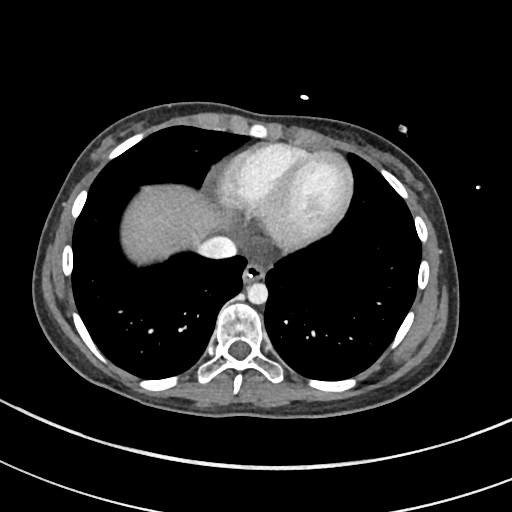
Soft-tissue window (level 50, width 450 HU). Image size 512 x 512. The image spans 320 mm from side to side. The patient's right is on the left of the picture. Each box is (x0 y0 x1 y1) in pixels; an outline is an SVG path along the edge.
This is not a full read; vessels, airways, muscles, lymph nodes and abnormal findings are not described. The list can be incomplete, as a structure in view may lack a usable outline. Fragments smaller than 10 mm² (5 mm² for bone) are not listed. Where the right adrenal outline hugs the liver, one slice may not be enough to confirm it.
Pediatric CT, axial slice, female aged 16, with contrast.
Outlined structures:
The vertebral canal is at (230 341 249 359). The right lung is at outline M173 126L235 134L241 136L243 142L213 162L198 186L183 181L138 185L117 221L119 252L137 270L158 266L189 252L210 260L239 256L243 260V269L241 288L219 308L213 330L197 360L180 373L148 379L117 365L92 338L74 298L72 238L90 187L106 165L151 134Z with a hole M184 323L188 328L183 332H178L177 329Z. Left lung at outline M351 154L372 166L405 203L421 244L417 285L411 305L393 338L369 366L344 379H314L292 368L270 339L264 322L269 295L266 275L284 258L331 235L346 217L354 195V173L348 158Z. Heart at outline M265 140L332 150L346 162L352 176L349 203L332 229L324 236L287 252H281L268 237L216 203L203 190V183L217 162Z. Esophagus at (242 263 265 284). Right breast at outline M145 118H150L152 121L145 129L116 144L93 163L89 162L88 157L91 150L104 135L119 126Z. The left breast is at outline M362 141L379 146L391 152L406 163L427 186L432 196L431 201L425 203L418 194L397 174L361 149L357 144Z. Liver: outline M153 185H181L198 191L231 217L230 230L210 233L195 246L172 251L157 259L143 262L132 260L122 247V219L135 196Z. Bone: (62 246 72 274); (72 191 86 217); outline M74 314H76L81 320L96 350L104 361L101 360L82 339L74 323Z; outline M139 134L141 135V138L134 144L114 157L111 158L109 156L112 151L120 144Z; (140 377 176 390); outline M236 304H244L257 314L262 333L259 351L266 359L281 369L282 379L280 381L274 383L253 367L239 370L228 367L205 383L199 381L198 369L216 355L219 342L215 332L218 327L219 316L224 308Z with a hole M241 339L251 346L252 351L245 359L239 361L232 357L227 349L232 342Z; (233 375 241 393); (250 125 266 136); (310 380 354 391); outline M383 170L392 175L403 186L407 194L406 197H403L391 185L383 175Z; outline M410 312L413 314V320L411 325L399 343L393 347L392 345L395 340L396 334Z; (415 217 427 241); (418 261 429 288). Body surface (skin): outline M172 102H217L266 115L296 114L340 120L374 132L400 148L425 173L437 193L457 267L459 323L453 347L442 366L416 389L394 401L357 413L318 419L174 415L141 405L95 385L77 373L52 346L34 310L32 274L42 229L70 169L99 134L135 112Z.